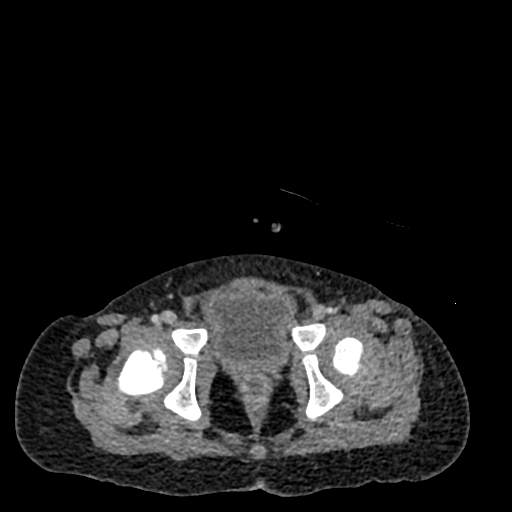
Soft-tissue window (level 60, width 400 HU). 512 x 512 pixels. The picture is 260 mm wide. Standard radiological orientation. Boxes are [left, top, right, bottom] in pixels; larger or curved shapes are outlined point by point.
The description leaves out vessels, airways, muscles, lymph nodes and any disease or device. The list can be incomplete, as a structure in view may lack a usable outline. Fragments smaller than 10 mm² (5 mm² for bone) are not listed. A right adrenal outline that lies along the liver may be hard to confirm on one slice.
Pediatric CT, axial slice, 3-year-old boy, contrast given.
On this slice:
- Right femoral head: [116, 348, 168, 395]
- Urinary bladder: outline 256,289 267,294 286,292 295,298 296,310 288,331 287,358 280,364 224,363 214,354 201,301 213,293
- Rectum: [239, 371, 271, 413]
- Left femoral head: [332, 337, 363, 375]
- Other bones: outline 185,358 191,358 195,360 194,393 195,400 200,410 200,415 195,420 189,420 181,416 166,407 164,403 164,399 166,396 182,380 184,374; [172, 328, 207, 354]; [292, 324, 325, 351]; outline 309,354 315,355 318,363 318,369 322,376 342,394 341,399 337,403 313,419 306,413 306,408 310,399 310,384 303,359
- Skin surface: outline 228,254 274,254 342,272 371,284 421,317 445,344 465,387 469,430 457,458 436,475 418,481 369,483 298,496 260,491 167,495 55,472 34,462 18,440 14,411 20,372 39,335 54,321 93,312 166,270